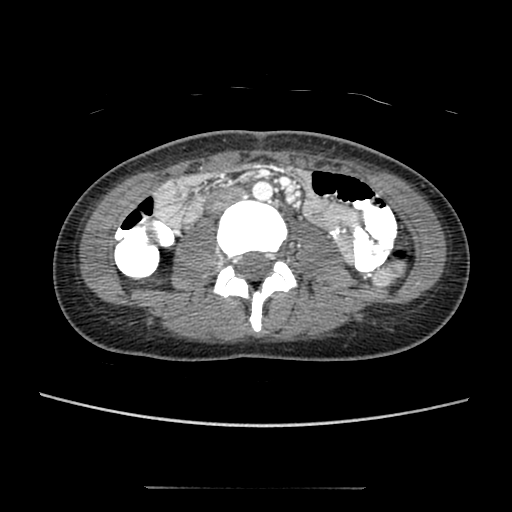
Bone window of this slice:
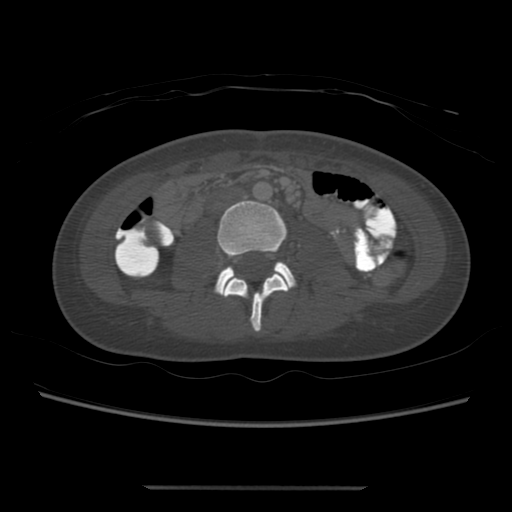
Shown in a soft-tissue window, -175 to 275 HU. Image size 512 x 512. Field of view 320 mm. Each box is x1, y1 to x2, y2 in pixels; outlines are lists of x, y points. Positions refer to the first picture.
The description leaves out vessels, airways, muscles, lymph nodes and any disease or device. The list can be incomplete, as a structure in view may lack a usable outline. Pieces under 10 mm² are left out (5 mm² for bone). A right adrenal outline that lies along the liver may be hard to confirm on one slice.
Axial CT, 15 y, girl, IV and oral contrast given.
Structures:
Small intestine: x1=156 y1=172 x2=218 y2=229; outline [282, 166, 350, 174, 375, 190, 390, 208, 396, 222, 395, 238, 386, 259, 368, 271, 360, 271, 348, 263, 335, 236, 303, 215, 304, 185, 295, 173]. Large intestine at outline [149, 192, 154, 195, 156, 216, 164, 224, 174, 229, 177, 236, 171, 246, 159, 252, 156, 268, 150, 275, 141, 278, 131, 277, 116, 267, 114, 233, 118, 223, 130, 207]; outline [402, 241, 408, 244, 412, 251, 411, 262, 407, 273, 399, 282, 388, 288, 381, 289, 374, 286, 371, 281, 371, 276, 373, 272, 389, 260, 395, 246]. The bones are at x1=214 y1=266 x2=247 y2=297; outline [242, 201, 259, 202, 267, 205, 273, 208, 283, 220, 287, 232, 275, 251, 251, 250, 230, 257, 218, 245, 218, 228, 224, 211, 231, 205]; outline [277, 262, 282, 262, 289, 268, 294, 277, 295, 284, 286, 291, 273, 292, 263, 301, 261, 307, 261, 327, 258, 331, 256, 331, 252, 327, 250, 322, 250, 316, 252, 311, 252, 298, 253, 295, 262, 288, 265, 279, 273, 273, 274, 265]. Skin surface: outline [218, 130, 300, 130, 327, 134, 377, 150, 424, 177, 450, 204, 467, 239, 467, 284, 452, 315, 430, 337, 414, 347, 392, 355, 352, 361, 265, 357, 171, 361, 115, 353, 83, 337, 64, 315, 52, 275, 56, 242, 72, 207, 93, 183, 125, 160, 173, 140].